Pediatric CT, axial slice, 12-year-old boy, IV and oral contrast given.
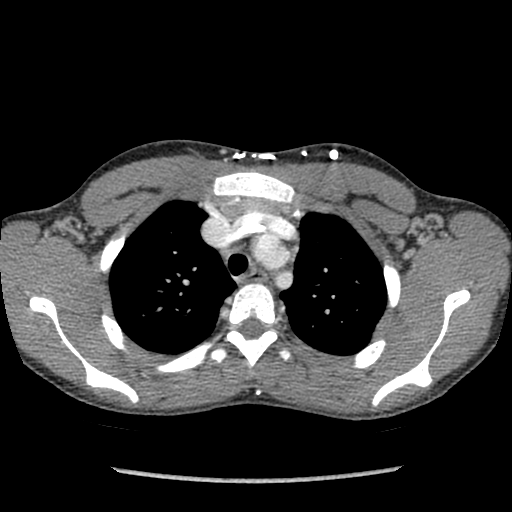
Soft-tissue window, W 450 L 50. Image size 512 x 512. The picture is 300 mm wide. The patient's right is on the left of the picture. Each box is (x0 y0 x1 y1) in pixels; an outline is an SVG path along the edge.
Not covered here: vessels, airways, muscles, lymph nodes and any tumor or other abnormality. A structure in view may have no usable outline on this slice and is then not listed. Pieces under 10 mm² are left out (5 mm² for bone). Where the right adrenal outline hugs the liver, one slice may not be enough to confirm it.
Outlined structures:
The right lung is at outline M170 202H189L204 212L205 217L197 230L199 236L218 254L235 284L219 306L209 334L188 349L173 353L147 349L122 328L114 311L110 289L112 267L128 239L159 208Z with a hole M177 271L190 280L189 286L181 284V279L175 274Z. Thymus: outline M242 199L260 200L273 203L279 208L280 214H275L260 209H253L228 218L220 211V208L222 206L236 200Z. Spinal canal: (240 317 263 337). Esophagus at (244 267 268 282). Left lung: outline M308 214L335 216L348 224L381 269L385 305L368 341L353 353L324 351L299 337L292 328L286 303L281 297L294 283L296 258L302 241L301 223Z. The bones are at outline M33 297L46 298L53 303L57 315V323L63 335L75 349L77 354L74 353L64 343L54 321L47 314L40 311H35L31 308L30 300Z; outline M82 360H84L96 369L125 383L135 392L137 399L133 401L127 395L115 389L108 387H94L90 385L86 379V370Z; outline M121 238L123 239V244L121 248L111 263L105 269H102L100 267V261L104 249L111 242Z; outline M104 316H107L113 320L119 327L122 340L121 347H117L114 345L108 337L102 323V318Z; outline M202 345H205L207 347L203 358L199 363L193 367L178 371H164L161 369L162 366Z; (212 350 224 361); (214 172 293 201); outline M232 331L238 332L247 340L257 339L267 331L274 332L276 337L251 365L240 350L228 340L227 336Z; (230 284 274 323); (282 352 288 358); (356 341 384 367); outline M460 290H466L469 293V298L466 302L452 311L447 321V329L445 333L440 342L431 352L427 368L431 379L429 383L425 386H420L414 383H406L386 394L376 404H374V396L381 387L415 367L433 348L440 335L444 323V302L448 295Z; (384 267 399 305). The skin surface is at outline M172 139L210 142L257 152L317 143L348 144L379 156L430 192L467 200L492 212L510 228L511 272L510 298L490 352L433 401L399 415L374 420L339 419L264 405H236L169 416L124 414L83 403L40 377L23 360L1 299V221L13 214L62 200L101 165L126 150Z.